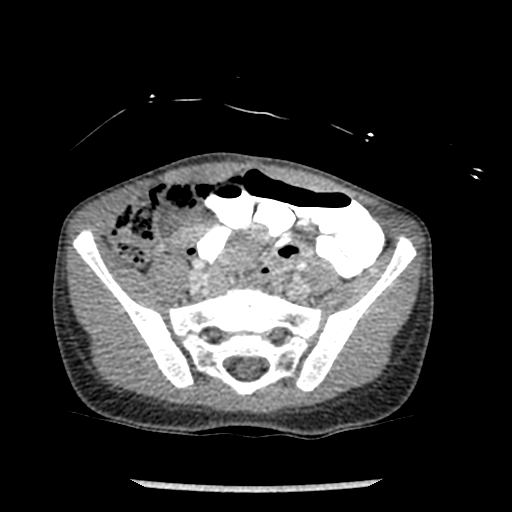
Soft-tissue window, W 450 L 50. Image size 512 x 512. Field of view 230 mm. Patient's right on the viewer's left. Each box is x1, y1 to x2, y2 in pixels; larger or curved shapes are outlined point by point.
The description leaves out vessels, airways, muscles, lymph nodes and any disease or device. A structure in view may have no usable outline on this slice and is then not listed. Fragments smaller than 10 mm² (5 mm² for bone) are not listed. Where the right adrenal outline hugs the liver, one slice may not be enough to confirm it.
CT, axial slice, female aged 6, with intravenous and oral contrast.
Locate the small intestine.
Outline [247, 170, 260, 171, 291, 184, 347, 192, 381, 228, 384, 238, 382, 250, 350, 279, 311, 282, 306, 281, 298, 270, 291, 269, 303, 258, 303, 248, 298, 242, 281, 243, 271, 248, 256, 265, 252, 277, 224, 271, 200, 260, 165, 258, 162, 253, 162, 219, 166, 213, 173, 208, 193, 205, 205, 184]; 34.0 cm².
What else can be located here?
- Large intestine: outline [177, 182, 198, 184, 201, 192, 197, 202, 188, 208, 180, 208, 176, 205, 164, 207, 159, 215, 159, 253, 145, 265, 126, 264, 115, 255, 110, 245, 110, 233, 119, 210, 129, 198, 152, 185]; outline [285, 243, 300, 244, 304, 249, 303, 254, 299, 258, 283, 267, 262, 276, 257, 275, 254, 272, 254, 268, 259, 262, 268, 253]; 10.2 cm²
- Bones: outline [88, 230, 113, 280, 137, 304, 150, 308, 160, 315, 171, 340, 185, 358, 192, 383, 184, 387, 177, 387, 167, 378, 129, 314, 74, 247, 74, 240, 83, 231]; outline [246, 288, 318, 309, 321, 319, 318, 328, 305, 341, 307, 346, 291, 375, 249, 394, 241, 394, 221, 378, 198, 369, 183, 344, 187, 336, 194, 334, 210, 345, 219, 345, 236, 335, 255, 335, 275, 347, 281, 347, 296, 335, 285, 326, 258, 333, 244, 329, 229, 332, 206, 325, 197, 332, 189, 329, 182, 336, 174, 331, 169, 310, 224, 296, 229, 290] with a hole [237, 354, 263, 356, 270, 363, 270, 369, 254, 382, 239, 382, 221, 364, 226, 357]; outline [401, 237, 410, 241, 416, 254, 392, 283, 368, 306, 367, 312, 358, 319, 323, 379, 313, 389, 304, 391, 297, 386, 296, 382, 305, 360, 319, 340, 328, 317, 351, 307, 375, 285, 391, 261]
- Skin surface: outline [216, 152, 284, 160, 314, 168, 402, 206, 424, 225, 431, 245, 433, 270, 431, 330, 417, 381, 403, 404, 387, 418, 367, 427, 318, 438, 298, 438, 245, 427, 172, 434, 110, 421, 90, 409, 74, 390, 60, 355, 52, 313, 56, 252, 66, 218, 81, 202, 115, 184, 187, 157]